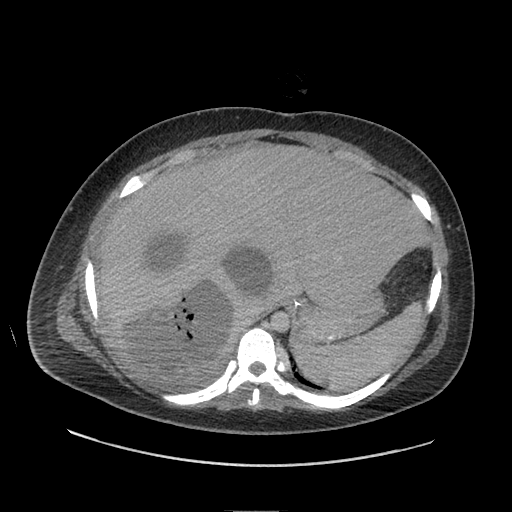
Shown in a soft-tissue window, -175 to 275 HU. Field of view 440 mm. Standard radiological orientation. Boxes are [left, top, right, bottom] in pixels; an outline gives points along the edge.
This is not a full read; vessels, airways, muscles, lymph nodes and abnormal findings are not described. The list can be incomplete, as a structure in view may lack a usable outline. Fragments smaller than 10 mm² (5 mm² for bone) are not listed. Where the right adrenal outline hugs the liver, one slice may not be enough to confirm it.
Transverse CT slice, boy, 15 years old, IV and oral contrast given.
Anatomy:
The spinal canal is at [249, 362, 264, 374]. Esophagus at [287, 297, 306, 315]. Liver at outline 273,145 313,148 374,176 406,199 422,216 429,230 429,245 415,247 404,254 366,297 349,307 334,309 320,305 310,300 304,291 278,303 241,330 224,367 205,387 178,392 148,384 120,356 102,321 98,263 108,224 131,195 167,172 227,154. The spleen is at outline 412,302 421,303 417,324 397,359 380,375 352,387 333,389 310,379 304,373 294,352 294,339 317,345 350,340 394,317. Stomach: outline 377,290 381,290 382,293 383,309 378,319 367,328 352,335 330,341 311,341 298,336 298,318 309,306 331,311 343,311 358,305. Skeleton at [85, 263, 97, 317]; outline 135,176 139,177 139,179 144,183 141,187 131,193 120,197 120,194 125,185 129,180; outline 255,328 262,329 271,336 276,354 274,371 284,382 297,389 316,395 341,396 361,389 386,374 388,376 370,394 338,408 316,406 292,392 280,393 269,382 249,380 242,382 231,391 226,388 208,400 193,404 179,404 165,397 188,394 208,387 224,374 232,360 235,362 235,367 230,374 231,379 239,368 237,356 240,340 with a hole 257,360 263,363 266,369 256,377 248,371 248,366; [248, 388, 259, 404]; [277, 362, 284, 371]; outline 413,194 422,197 427,202 430,207 430,219 426,218 419,210 412,198; outline 438,271 441,277 440,291 433,308 429,311 428,300 430,296 431,285. Outer skin contour: outline 225,106 280,112 334,112 368,120 408,139 437,167 461,213 471,253 475,289 473,325 465,358 453,379 437,395 399,413 344,429 293,435 229,435 185,429 128,413 56,380 38,365 26,332 30,291 48,241 74,194 108,155 140,131 181,114.